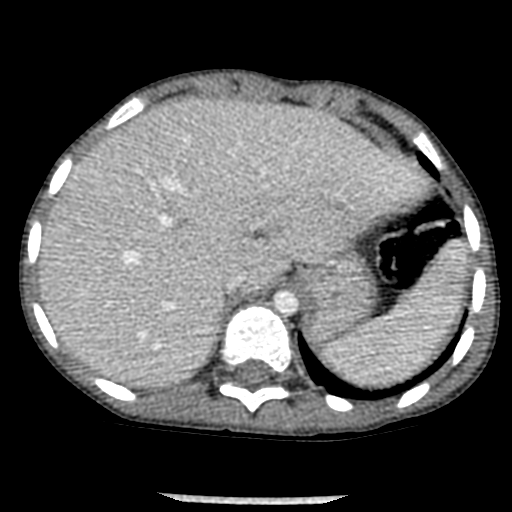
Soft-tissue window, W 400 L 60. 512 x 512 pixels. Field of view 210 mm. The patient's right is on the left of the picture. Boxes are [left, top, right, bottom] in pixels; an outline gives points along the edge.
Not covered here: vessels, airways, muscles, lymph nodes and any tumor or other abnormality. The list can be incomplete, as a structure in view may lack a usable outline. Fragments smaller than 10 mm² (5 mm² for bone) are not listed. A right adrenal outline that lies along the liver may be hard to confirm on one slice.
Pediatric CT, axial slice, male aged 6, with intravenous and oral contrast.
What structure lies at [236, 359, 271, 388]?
Spinal canal.
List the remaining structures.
Left lung: [303, 347, 333, 384]
Liver: outline 188,99 270,102 320,110 346,123 415,170 431,187 419,199 365,227 345,249 319,260 295,260 278,282 265,289 239,289 230,293 225,299 214,341 202,364 176,385 138,387 95,371 65,345 48,316 41,294 39,266 42,243 60,193 81,161 98,143 154,108
Spleen: outline 458,239 464,242 467,253 463,298 455,322 433,358 414,373 382,385 362,385 343,376 321,349 386,312 436,256
Stomach: outline 348,251 359,253 369,264 376,284 375,305 368,317 338,336 323,342 312,342 309,334 314,306 296,290 294,272 300,266 314,266
Large intestine: outline 436,193 443,194 448,199 458,217 462,233 445,243 406,289 394,292 383,283 376,267 376,251 382,226 392,216
Bones: [28, 222, 41, 262]; [33, 304, 57, 347]; [49, 159, 71, 194]; [95, 379, 134, 400]; [107, 98, 143, 128]; outline 224,384 230,384 236,387 243,388 251,393 266,387 280,387 288,394 282,398 266,399 253,411 251,411 238,398 223,394 220,391 220,387; outline 252,306 265,308 281,320 287,332 290,356 282,371 275,370 259,358 249,357 242,362 232,364 225,357 223,350 226,347 225,338 228,324 237,313; [326, 395, 351, 411]; [398, 383, 428, 407]; [414, 133, 441, 168]; [453, 327, 473, 364]; [464, 206, 480, 250]; [472, 268, 486, 311]
Skin surface: outline 212,68 247,69 287,78 328,79 361,86 417,116 457,164 473,188 489,225 499,279 500,316 495,342 485,366 456,398 425,415 362,433 284,440 225,432 191,432 137,423 113,414 69,382 42,353 24,318 18,263 24,225 44,179 64,150 130,93 168,76